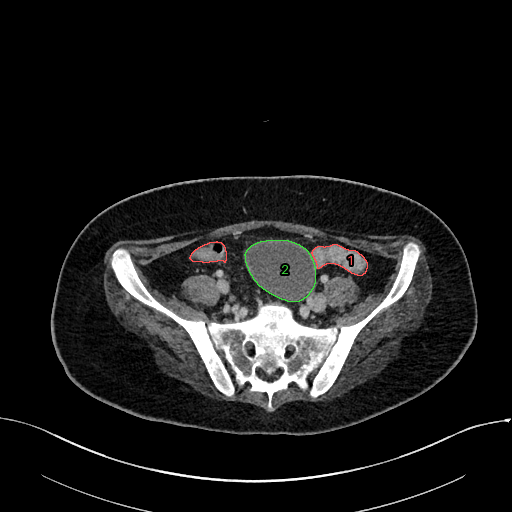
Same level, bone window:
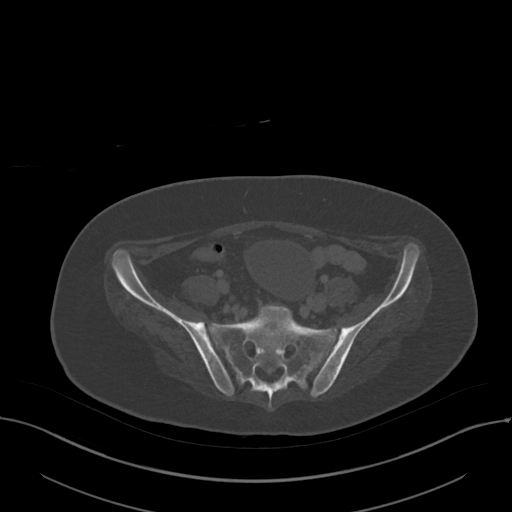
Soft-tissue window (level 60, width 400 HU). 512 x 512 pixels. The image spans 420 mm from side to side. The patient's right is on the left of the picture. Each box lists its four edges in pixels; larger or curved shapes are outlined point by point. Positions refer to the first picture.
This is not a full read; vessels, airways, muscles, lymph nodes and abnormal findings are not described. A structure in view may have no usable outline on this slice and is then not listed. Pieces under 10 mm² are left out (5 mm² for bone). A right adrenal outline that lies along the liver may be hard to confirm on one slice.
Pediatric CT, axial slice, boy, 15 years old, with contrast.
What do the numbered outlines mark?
1: large intestine
2: urinary bladder
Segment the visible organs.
[{"structure": "large intestine", "location": ["outline (216, 241) (221, 242) (225, 247) (225, 262) (222, 260) (209, 262) (192, 261) (189, 258) (191, 253) (198, 247) (209, 242)", "outline (332, 244) (337, 244) (349, 250) (355, 250) (361, 254) (367, 262) (367, 268) (365, 273) (362, 275) (357, 275) (334, 263) (327, 263) (317, 268) (316, 262) (311, 253) (312, 250) (317, 246) (324, 247)"]},
{"structure": "urinary bladder", "location": ["outline (266, 240) (288, 240) (299, 244) (310, 254) (315, 267) (315, 283) (309, 294) (303, 299) (299, 301) (281, 299) (263, 289) (253, 279) (246, 265) (244, 254) (251, 245)"]},
{"structure": "skeleton", "location": ["outline (118, 250) (124, 251) (129, 256) (143, 286) (159, 304) (182, 319) (202, 321) (204, 323) (212, 347) (233, 387) (233, 392) (230, 395) (216, 387) (185, 328) (167, 314) (133, 296) (120, 283) (112, 266) (114, 253)", "outline (270, 305) (287, 308) (292, 319) (301, 326) (336, 329) (332, 344) (305, 375) (306, 386) (290, 381) (285, 388) (275, 391) (271, 399) (265, 391) (252, 390) (248, 380) (240, 382) (226, 352) (216, 344) (208, 328) (212, 323) (231, 324) (251, 320) (262, 307) with a hole (249, 339) (256, 346) (253, 362) (241, 350) with a hole (287, 344) (299, 347) (285, 359) (283, 349) with a hole (257, 365) (267, 368) (270, 373) (282, 367) (284, 373) (269, 384) (254, 375)", "outline (409, 244) (417, 247) (418, 255) (407, 288) (399, 298) (382, 308) (357, 333) (333, 383) (323, 393) (313, 396) (311, 391) (314, 379) (338, 340) (341, 328) (360, 322) (386, 298) (400, 270) (404, 250)"]},
{"structure": "outer skin contour", "location": ["outline (299, 174) (341, 178) (400, 194) (428, 208) (453, 233) (469, 267) (477, 306) (477, 324) (467, 350) (440, 381) (388, 411) (333, 431) (311, 435) (240, 435) (143, 419) (95, 399) (70, 379) (54, 348) (50, 319) (66, 255) (76, 237) (95, 216) (125, 198) (176, 182) (223, 176)"]}]